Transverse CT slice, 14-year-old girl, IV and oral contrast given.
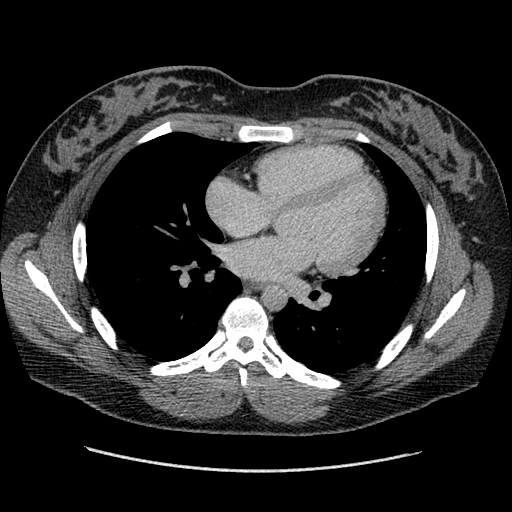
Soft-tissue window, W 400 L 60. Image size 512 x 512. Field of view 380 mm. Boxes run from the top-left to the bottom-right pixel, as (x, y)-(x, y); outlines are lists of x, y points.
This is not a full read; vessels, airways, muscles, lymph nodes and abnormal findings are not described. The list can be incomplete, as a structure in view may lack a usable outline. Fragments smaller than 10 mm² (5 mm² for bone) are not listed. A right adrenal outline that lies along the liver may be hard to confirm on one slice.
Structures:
Vertebral canal at (238, 338)-(252, 349). The right lung is at outline (173, 132) (253, 146) (222, 167) (205, 188) (205, 211) (222, 239) (211, 241) (197, 234) (209, 249) (209, 254) (218, 259) (217, 266) (239, 279) (241, 290) (225, 306) (217, 318) (213, 334) (200, 347) (164, 361) (131, 345) (105, 315) (88, 268) (86, 228) (94, 200) (119, 162) (142, 144) with a hole (183, 201) (188, 207) (190, 226) (185, 224) (181, 210) with a hole (169, 221) (178, 226) (171, 227) (167, 223) with a hole (154, 225) (167, 229) (186, 243) (162, 234) with a hole (192, 259) (200, 268) (190, 272) (193, 281) (184, 289) (177, 283) (179, 274) (167, 268) (172, 263) (188, 263) with a hole (214, 268) (218, 273) (207, 284) (201, 274); area 134.1 cm². Left lung: outline (367, 144) (382, 152) (401, 170) (421, 202) (425, 215) (423, 273) (405, 315) (387, 342) (365, 361) (341, 371) (323, 373) (311, 369) (285, 351) (276, 336) (274, 319) (290, 300) (321, 312) (332, 301) (332, 294) (323, 287) (327, 280) (337, 280) (342, 276) (349, 278) (360, 271) (370, 270) (362, 268) (361, 264) (384, 235) (390, 215) (390, 196) (380, 168) (364, 148); area 76.7 cm². Heart: outline (315, 141) (338, 141) (356, 146) (377, 168) (388, 196) (388, 217) (380, 239) (354, 269) (341, 275) (305, 282) (254, 282) (242, 278) (224, 259) (224, 237) (206, 209) (208, 185) (225, 167) (261, 147); area 116.2 cm². Esophagus at (243, 282)-(260, 291). Right breast at outline (180, 66) (205, 68) (230, 80) (238, 94) (233, 108) (176, 111) (149, 118) (109, 145) (62, 190) (51, 192) (40, 188) (33, 168) (34, 150) (55, 119) (104, 86) (135, 74); area 60.0 cm². Left breast at outline (327, 77) (372, 80) (398, 86) (423, 96) (458, 118) (493, 164) (503, 199) (501, 213) (486, 225) (462, 226) (452, 215) (435, 181) (405, 150) (355, 121) (298, 112) (294, 105) (296, 91) (304, 84); area 69.4 cm². Bone at outline (26, 261) (29, 261) (47, 278) (48, 283) (56, 298) (68, 315) (81, 328) (81, 331) (73, 328) (52, 299) (34, 285) (25, 267); (72, 225)-(86, 279); outline (94, 308) (100, 313) (113, 330) (115, 348) (111, 347) (108, 344) (94, 324) (92, 319) (92, 310); outline (166, 122) (169, 122) (170, 131) (153, 137) (151, 139) (140, 141) (140, 139) (148, 132); outline (246, 297) (261, 306) (267, 320) (266, 335) (274, 339) (283, 353) (309, 370) (332, 378) (338, 384) (333, 388) (320, 388) (300, 382) (287, 372) (281, 377) (274, 377) (257, 360) (243, 364) (233, 358) (214, 371) (207, 371) (201, 365) (185, 373) (156, 375) (152, 372) (152, 368) (161, 363) (179, 360) (194, 353) (218, 331) (224, 333) (226, 328) (222, 318) (228, 307) (233, 301) with a hole (245, 335) (253, 340) (253, 347) (246, 353) (236, 345) with a hole (226, 338) (227, 341) (209, 357) (208, 352) with a hole (264, 338) (282, 359) (281, 363) (263, 344); (239, 126)-(292, 142); (239, 368)-(246, 386); (356, 133)-(368, 141); outline (408, 326) (411, 327) (411, 331) (408, 339) (402, 348) (387, 364) (379, 368) (377, 365) (382, 357) (382, 354) (386, 346); outline (462, 289) (465, 292) (459, 307) (430, 337) (426, 337) (425, 334) (434, 325) (443, 309) (453, 296); (426, 206)-(438, 280). Body surface (skin) at outline (161, 66) (207, 66) (244, 84) (267, 87) (294, 86) (326, 74) (376, 78) (409, 88) (435, 101) (475, 134) (493, 162) (509, 214) (511, 271) (510, 293) (497, 338) (481, 375) (472, 387) (370, 427) (326, 435) (279, 437) (188, 433) (138, 425) (97, 411) (32, 377) (18, 349) (1, 294) (1, 218) (12, 181) (41, 133) (70, 105) (112, 80).